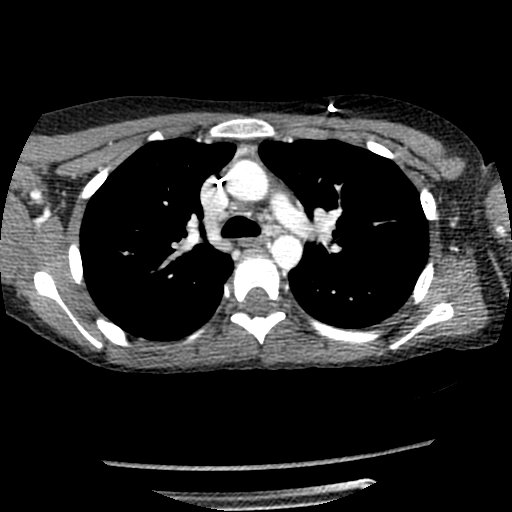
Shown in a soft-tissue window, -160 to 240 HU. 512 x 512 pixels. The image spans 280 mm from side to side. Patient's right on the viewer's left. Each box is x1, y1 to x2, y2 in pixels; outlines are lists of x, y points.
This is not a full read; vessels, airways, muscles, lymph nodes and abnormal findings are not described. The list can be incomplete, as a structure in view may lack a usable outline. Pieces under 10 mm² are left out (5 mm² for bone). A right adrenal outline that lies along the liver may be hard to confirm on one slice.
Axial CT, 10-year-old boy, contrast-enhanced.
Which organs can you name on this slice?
Right lung, esophagus, spinal canal and left lung.
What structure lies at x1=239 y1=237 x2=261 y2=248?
Esophagus.
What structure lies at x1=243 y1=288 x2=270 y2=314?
Spinal canal.
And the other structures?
- Right lung: outline [177, 138, 208, 145, 227, 143, 234, 146, 234, 151, 218, 171, 209, 174, 201, 183, 201, 217, 194, 212, 189, 215, 183, 227, 185, 235, 170, 244, 172, 251, 149, 272, 154, 274, 163, 269, 201, 243, 227, 254, 233, 267, 223, 283, 217, 306, 204, 323, 175, 339, 149, 339, 123, 329, 96, 304, 84, 276, 80, 230, 90, 199, 123, 162, 150, 142]; x1=222 y1=228 x2=230 y2=237
- Left lung: outline [298, 140, 337, 140, 386, 158, 403, 173, 419, 195, 427, 222, 425, 263, 403, 303, 376, 323, 363, 327, 326, 323, 307, 312, 292, 291, 288, 275, 299, 264, 307, 244, 323, 246, 329, 254, 342, 250, 332, 234, 343, 211, 342, 185, 333, 184, 337, 193, 336, 207, 326, 209, 317, 206, 309, 215, 294, 191, 260, 156, 259, 148, 264, 142, 291, 144]
- Skeleton: outline [41, 271, 45, 272, 51, 277, 58, 295, 68, 311, 83, 329, 101, 344, 100, 347, 94, 345, 79, 330, 67, 312, 53, 298, 46, 295, 42, 295, 38, 292, 35, 287, 34, 276, 35, 274]; x1=68 y1=245 x2=82 y2=282; x1=82 y1=170 x2=106 y2=197; outline [98, 320, 103, 320, 105, 322, 109, 322, 117, 326, 123, 334, 125, 343, 123, 345, 120, 345, 110, 340, 98, 327]; x1=149 y1=132 x2=161 y2=139; x1=211 y1=119 x2=273 y2=137; x1=225 y1=286 x2=228 y2=294; outline [277, 312, 282, 312, 285, 315, 285, 317, 274, 324, 269, 329, 263, 337, 262, 342, 260, 342, 252, 333, 244, 327, 231, 320, 231, 317, 237, 313, 243, 313, 250, 319, 253, 319, 255, 317, 266, 318, 271, 314]; x1=234 y1=257 x2=279 y2=301; x1=322 y1=328 x2=332 y2=333; x1=345 y1=335 x2=373 y2=340; x1=368 y1=142 x2=392 y2=157; outline [440, 303, 447, 303, 451, 306, 453, 314, 450, 318, 443, 321, 436, 321, 426, 325, 403, 343, 394, 348, 391, 347, 393, 344, 406, 336, 418, 326, 435, 306]; outline [430, 264, 433, 271, 432, 279, 426, 294, 422, 299, 417, 301, 414, 295, 416, 283, 423, 271]; x1=421 y1=190 x2=435 y2=219
- Outer skin contour: outline [346, 94, 386, 96, 438, 114, 469, 137, 497, 174, 510, 210, 510, 299, 499, 331, 489, 344, 477, 349, 438, 351, 374, 367, 130, 373, 105, 369, 77, 357, 23, 325, 6, 308, 1, 298, 1, 210, 22, 151, 38, 122, 48, 113, 93, 100, 128, 95, 287, 101]